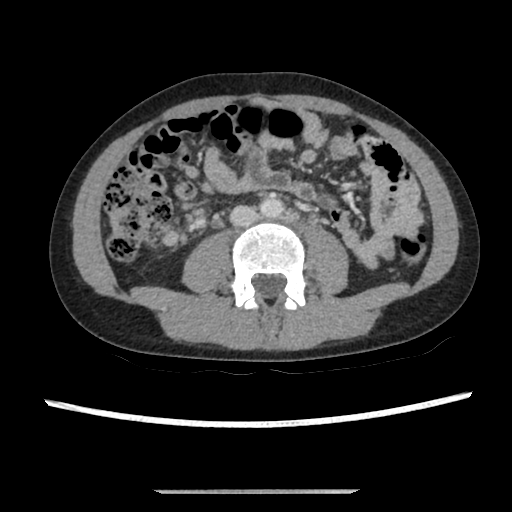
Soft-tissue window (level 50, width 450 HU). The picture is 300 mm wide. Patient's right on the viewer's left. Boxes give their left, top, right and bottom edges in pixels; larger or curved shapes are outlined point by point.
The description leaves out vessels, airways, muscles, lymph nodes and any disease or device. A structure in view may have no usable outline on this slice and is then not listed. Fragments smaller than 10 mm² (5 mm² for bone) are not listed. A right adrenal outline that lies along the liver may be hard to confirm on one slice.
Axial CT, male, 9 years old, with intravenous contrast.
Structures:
Large intestine at outline (123, 164) (132, 168) (149, 186) (171, 198) (174, 206) (173, 217) (167, 224) (167, 232) (162, 242) (157, 247) (140, 243) (136, 257) (129, 262) (116, 261) (106, 251) (105, 239) (111, 232) (111, 223) (102, 205) (102, 195) (111, 174); left=238, top=106, right=303, bottom=137; left=398, top=232, right=428, bottom=264. Small intestine at outline (232, 102) (240, 107) (236, 120) (247, 133) (257, 136) (266, 130) (277, 138) (293, 139) (292, 152) (279, 149) (267, 152) (270, 168) (287, 171) (295, 180) (311, 183) (320, 196) (324, 193) (331, 195) (347, 211) (356, 233) (364, 241) (373, 233) (367, 220) (371, 177) (363, 174) (358, 166) (364, 155) (356, 153) (332, 160) (328, 155) (329, 143) (335, 133) (345, 134) (344, 122) (347, 119) (362, 124) (372, 135) (385, 138) (419, 181) (422, 200) (417, 207) (425, 214) (425, 225) (415, 235) (396, 235) (395, 259) (386, 261) (379, 256) (380, 267) (369, 270) (353, 255) (324, 208) (286, 191) (256, 189) (232, 194) (198, 193) (188, 201) (178, 198) (173, 192) (175, 184) (187, 179) (197, 186) (205, 180) (203, 155) (210, 145) (219, 148) (220, 157) (238, 177) (243, 174) (245, 156) (230, 152) (222, 140) (210, 133) (206, 124) (198, 132) (183, 134) (191, 154) (189, 164) (199, 170) (196, 178) (172, 166) (163, 168) (159, 172) (168, 182) (168, 189) (164, 191) (152, 186) (126, 161) (138, 140) (159, 123); outline (252, 95) (263, 96) (294, 104) (309, 109) (318, 115) (328, 128) (328, 136) (325, 143) (317, 149) (317, 159) (313, 163) (306, 164) (300, 159) (299, 156) (309, 146) (309, 144) (300, 136) (306, 127) (302, 116) (293, 109) (283, 106) (269, 107) (250, 104) (248, 99). Bones at outline (264, 223) (288, 228) (302, 246) (305, 303) (302, 306) (297, 303) (295, 309) (288, 309) (285, 306) (288, 297) (284, 290) (287, 278) (280, 272) (255, 273) (250, 282) (254, 289) (256, 307) (246, 308) (242, 304) (236, 305) (232, 287) (235, 279) (234, 245) (246, 230). Skin surface: outline (225, 72) (298, 72) (332, 80) (399, 115) (445, 157) (460, 179) (473, 208) (479, 235) (479, 260) (467, 297) (443, 323) (404, 343) (366, 353) (310, 361) (254, 362) (137, 353) (101, 340) (74, 319) (58, 295) (49, 258) (54, 212) (73, 168) (119, 117) (146, 98) (190, 78).